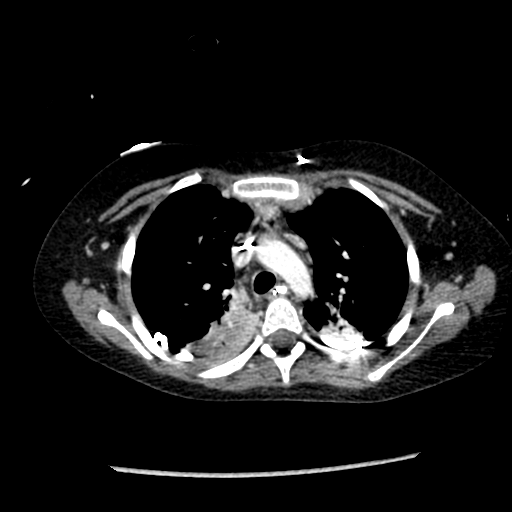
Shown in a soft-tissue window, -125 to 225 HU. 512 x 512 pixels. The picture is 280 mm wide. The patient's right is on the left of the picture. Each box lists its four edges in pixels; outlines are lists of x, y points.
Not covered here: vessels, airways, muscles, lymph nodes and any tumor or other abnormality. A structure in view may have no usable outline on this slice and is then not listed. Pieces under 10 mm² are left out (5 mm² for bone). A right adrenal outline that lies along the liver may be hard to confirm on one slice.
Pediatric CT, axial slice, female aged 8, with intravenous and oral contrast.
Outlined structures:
| Organ or tissue | Where |
|---|---|
| Right lung | outline (191, 186) (214, 188) (224, 200) (247, 207) (251, 218) (245, 228) (235, 233) (229, 246) (232, 283) (219, 292) (219, 316) (208, 323) (201, 336) (185, 341) (174, 351) (168, 345) (168, 337) (151, 329) (136, 305) (132, 293) (132, 266) (140, 234) (156, 209) (171, 194) with a hole (205, 281) (212, 285) (206, 292) (201, 289); 38.0 cm² |
| Esophagus | left=268, top=282, right=289, bottom=297 |
| Spinal canal | left=269, top=329, right=294, bottom=349 |
| Left lung | outline (341, 189) (357, 192) (379, 207) (405, 250) (405, 297) (395, 319) (373, 342) (363, 329) (341, 314) (346, 293) (343, 286) (337, 292) (335, 304) (328, 300) (324, 302) (329, 316) (319, 327) (316, 328) (304, 315) (304, 309) (318, 298) (314, 284) (314, 260) (306, 240) (289, 225) (288, 217) (307, 209) (328, 192) with a hole (337, 271) (347, 275) (349, 280) (344, 283) (338, 279) (335, 276); 34.5 cm² |
| Bones | outline (102, 309) (108, 312) (120, 325) (135, 338) (151, 356) (149, 359) (145, 357) (121, 331) (113, 326) (103, 324) (99, 320) (98, 313); outline (132, 236) (134, 238) (135, 248) (133, 257) (128, 268) (128, 273) (118, 266) (122, 261) (123, 250); outline (135, 316) (137, 316) (150, 335) (153, 338) (155, 337) (155, 342) (158, 347) (170, 361) (161, 358) (147, 348) (133, 327) (133, 321); left=170, top=174, right=201, bottom=191; outline (258, 335) (262, 338) (261, 343) (241, 367) (223, 376) (204, 377) (202, 375) (209, 369) (225, 363) (241, 354) (254, 342) (256, 336); left=233, top=177, right=298, bottom=199; left=261, top=344, right=275, bottom=356; left=262, top=298, right=301, bottom=335; outline (298, 342) (301, 342) (304, 345) (304, 349) (290, 366) (288, 372) (288, 380) (285, 382) (282, 373) (275, 363) (275, 361) (277, 359) (286, 358) (290, 356) (292, 353) (292, 349); outline (350, 180) (353, 180) (369, 189) (384, 205) (379, 205) (362, 192) (354, 188) (350, 183); outline (448, 302) (451, 303) (454, 307) (453, 311) (450, 314) (440, 316) (434, 321) (429, 326) (420, 340) (407, 353) (397, 359) (378, 379) (371, 380) (368, 377) (370, 373) (393, 361) (405, 351) (424, 331) (433, 317) (436, 308) (440, 304); outline (408, 313) (410, 315) (407, 329) (395, 343) (390, 345) (388, 342) (392, 329); left=407, top=246, right=419, bottom=282 |
| Skin surface | outline (338, 139) (378, 142) (412, 156) (451, 185) (510, 240) (510, 299) (490, 354) (468, 373) (424, 391) (379, 403) (198, 401) (158, 391) (89, 359) (65, 342) (42, 315) (34, 295) (33, 273) (46, 234) (80, 188) (126, 150) (148, 142) (192, 143) (242, 151) (293, 150) |